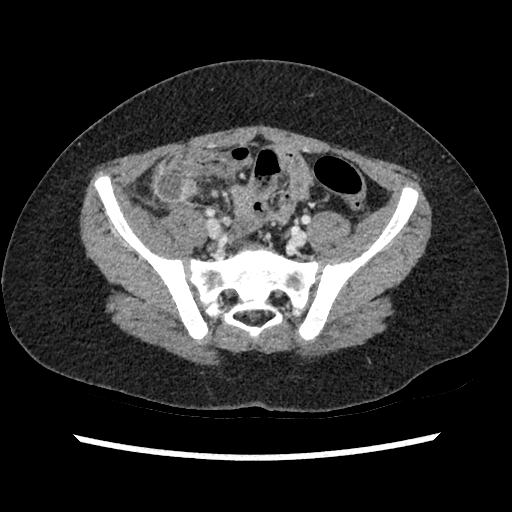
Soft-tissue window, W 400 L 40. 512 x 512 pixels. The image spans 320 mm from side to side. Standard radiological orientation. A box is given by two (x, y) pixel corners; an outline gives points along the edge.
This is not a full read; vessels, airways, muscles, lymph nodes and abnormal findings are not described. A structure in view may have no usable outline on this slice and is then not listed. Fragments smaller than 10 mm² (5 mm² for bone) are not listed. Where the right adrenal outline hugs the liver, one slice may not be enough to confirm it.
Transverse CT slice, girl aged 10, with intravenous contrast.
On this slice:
| Label | Position |
|---|---|
| Large intestine | (170, 149)-(210, 176); (312, 154)-(367, 210) |
| Small intestine | outline (264, 143) (288, 146) (308, 159) (313, 182) (310, 198) (299, 200) (294, 205) (294, 211) (284, 225) (267, 221) (257, 230) (238, 238) (230, 231) (233, 208) (228, 183) (206, 174) (206, 164) (213, 150) (245, 145) (253, 153) |
| Bones | outline (102, 176) (109, 178) (120, 211) (126, 223) (142, 244) (161, 258) (181, 261) (186, 283) (207, 328) (207, 332) (200, 339) (193, 337) (188, 331) (161, 276) (115, 228) (94, 184); outline (248, 250) (265, 250) (295, 262) (316, 262) (318, 265) (303, 307) (295, 307) (283, 290) (276, 288) (269, 292) (264, 303) (278, 312) (282, 320) (265, 327) (255, 336) (224, 319) (225, 314) (244, 302) (235, 289) (224, 288) (219, 292) (215, 299) (219, 311) (211, 315) (206, 310) (212, 302) (205, 303) (200, 299) (199, 290) (190, 279) (191, 260) (227, 260) with a hole (251, 308) (269, 308) (276, 315) (260, 328) (247, 326) (232, 317) (238, 310); outline (406, 187) (415, 190) (418, 196) (403, 226) (345, 281) (332, 302) (326, 320) (318, 333) (311, 339) (303, 338) (299, 329) (316, 296) (323, 269) (328, 264) (334, 265) (354, 260) (367, 251) (389, 223) (402, 191) |
| Skin surface | outline (257, 58) (316, 66) (364, 86) (421, 126) (459, 163) (489, 206) (510, 260) (510, 293) (494, 326) (463, 355) (435, 365) (383, 399) (318, 413) (179, 409) (86, 385) (42, 366) (16, 338) (1, 297) (1, 260) (18, 217) (38, 183) (55, 160) (86, 129) (146, 88) (192, 68) |